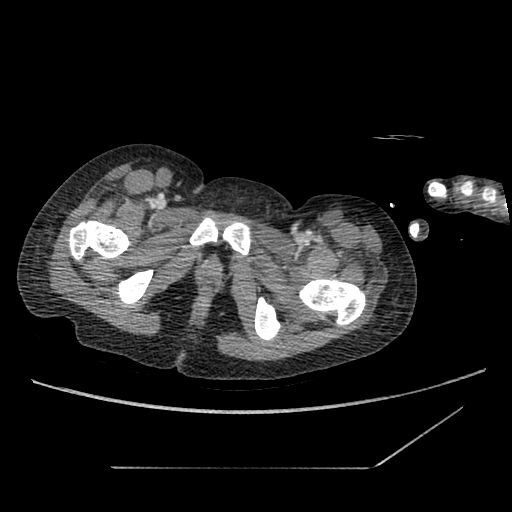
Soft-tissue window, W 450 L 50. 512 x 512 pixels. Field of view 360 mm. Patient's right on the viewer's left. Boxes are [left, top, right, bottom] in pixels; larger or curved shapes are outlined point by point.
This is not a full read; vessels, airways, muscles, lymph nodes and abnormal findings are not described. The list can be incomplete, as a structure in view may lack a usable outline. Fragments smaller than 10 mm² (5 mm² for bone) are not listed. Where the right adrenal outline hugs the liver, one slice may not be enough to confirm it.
CT, axial slice, female aged 15, IV contrast given.
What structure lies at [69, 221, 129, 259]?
Right proximal femur.
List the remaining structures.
Rectum: [199, 285, 212, 304]; 1.1 cm²
Left proximal femur: [299, 279, 364, 325]; 9.8 cm²
Other bones: outline 147,270 152,270 153,272 143,295 133,303 127,304 123,302 119,294 117,293 119,291 119,284 134,274; [189, 218, 217, 245]; [222, 222, 250, 255]; [254, 297, 280, 339]; [410, 224, 418, 236]; [428, 182, 445, 196]; [461, 182, 471, 195]; [483, 189, 495, 201]
Skin surface: outline 132,144 150,144 176,152 193,162 208,178 234,177 259,182 293,204 301,204 320,195 342,194 363,198 381,207 396,226 415,271 415,304 407,325 376,352 329,369 270,381 212,380 188,377 171,369 147,367 120,355 92,349 77,339 65,321 36,315 24,303 17,281 20,253 34,219 59,186 81,166 109,150; [406, 217, 430, 242]; outline 452,176 476,176 495,182 503,194 507,207 507,216 502,220 496,220 474,213 448,212 434,208 426,199 425,188 427,184 432,180